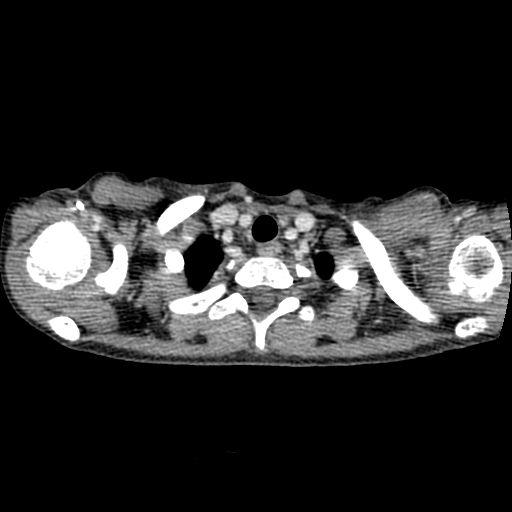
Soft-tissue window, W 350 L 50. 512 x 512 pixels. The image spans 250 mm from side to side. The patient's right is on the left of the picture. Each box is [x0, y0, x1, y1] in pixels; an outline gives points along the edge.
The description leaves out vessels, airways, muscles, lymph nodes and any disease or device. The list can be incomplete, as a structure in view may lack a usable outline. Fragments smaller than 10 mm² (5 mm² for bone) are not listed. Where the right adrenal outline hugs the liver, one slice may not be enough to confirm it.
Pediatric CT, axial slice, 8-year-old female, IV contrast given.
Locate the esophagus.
At [256, 239, 283, 255].
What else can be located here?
- Vertebral canal: [247, 287, 279, 312]
- Right lung: [185, 238, 221, 287]; area 2.9 cm²
- Left lung: [316, 254, 331, 276]
- Bone: outline 61,221 71,222 85,237 90,248 90,261 85,274 79,280 60,289 53,289 35,281 29,274 26,262 30,252 29,247 41,231; [50, 316, 79, 340]; outline 118,244 124,246 127,252 127,268 122,283 115,292 109,293 102,286 96,283 95,278 99,274 108,270 114,260 113,249; outline 192,196 200,196 203,198 200,207 180,222 178,222 166,231 162,232 158,225 160,216 172,204; [165, 250, 183, 273]; outline 216,286 222,286 224,289 223,293 201,312 177,313 171,308 171,305 177,300 202,293; outline 234,293 238,293 245,300 247,304 247,309 244,310 236,306 231,313 227,313 218,319 212,319 209,316 211,308 215,306 218,302 229,297; [235, 258, 292, 288]; outline 287,297 296,298 298,300 297,306 292,311 289,311 278,316 269,324 265,331 264,345 261,349 256,345 256,324 260,324 268,316 272,314 278,308 279,304; [296, 264, 309, 276]; [301, 307, 313, 320]; [334, 269, 357, 289]; outline 356,223 366,229 383,246 396,276 410,293 427,307 427,312 434,317 432,320 424,321 412,315 388,295 379,282 361,246 355,231; outline 475,235 483,236 491,242 502,264 500,283 491,298 482,302 475,301 467,293 454,294 449,292 451,280 449,265 453,253 461,242; [456, 318, 485, 336]
- Body surface (skin): outline 103,172 194,183 228,181 268,194 306,191 342,200 392,196 419,187 430,187 456,198 496,201 510,211 510,303 499,329 487,341 389,363 332,367 163,365 78,351 58,343 26,322 1,292 1,215 19,198 74,186